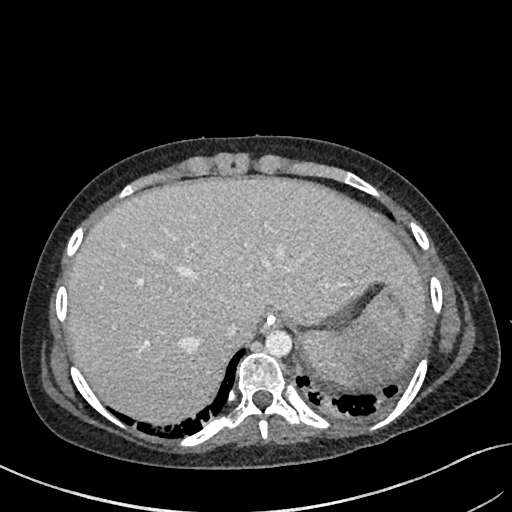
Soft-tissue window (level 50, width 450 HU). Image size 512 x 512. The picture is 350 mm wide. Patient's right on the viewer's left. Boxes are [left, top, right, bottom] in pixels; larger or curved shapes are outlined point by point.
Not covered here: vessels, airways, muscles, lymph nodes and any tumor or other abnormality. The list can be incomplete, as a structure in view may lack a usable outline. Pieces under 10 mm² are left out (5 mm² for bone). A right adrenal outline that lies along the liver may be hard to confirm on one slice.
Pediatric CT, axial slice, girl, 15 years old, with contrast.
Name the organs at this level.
Vertebral canal, right lung, left lung, esophagus, liver and spleen.
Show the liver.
Outline 244,177 288,178 327,187 365,209 398,237 417,265 426,296 423,328 412,355 398,371 405,315 392,290 378,282 345,308 316,324 297,321 273,306 265,307 252,338 230,357 213,398 182,421 153,423 104,405 79,372 67,331 69,273 87,234 111,208 140,194 188,182.
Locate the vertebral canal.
At [251, 389, 273, 407].
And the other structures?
Right lung: [122, 416, 131, 423]; outline 240,351 243,353 237,363 234,382 223,407 217,414 203,421 201,428 198,431 181,437 170,438 150,434 140,428 140,424 173,426 188,418 193,418 214,399 224,378 226,368 230,360
Left lung: [335, 394, 375, 415]; [384, 386, 395, 395]
Esophagus: [259, 306, 287, 335]
Spleen: outline 382,290 391,292 403,315 399,354 391,376 383,383 367,388 346,387 321,376 304,357 301,336 309,330 335,334 343,332
Bone: [55, 287, 66, 320]; outline 80,228 82,231 82,239 80,244 77,249 71,255 69,255 67,252 68,243 75,231; outline 73,367 78,371 105,411 122,424 123,427 113,422 99,412 81,394 72,378 71,369; [120, 186, 132, 197]; outline 255,353 265,353 277,362 284,382 280,395 293,410 296,409 287,393 290,385 303,402 328,425 320,428 301,420 298,423 291,423 281,414 275,412 267,414 265,411 271,405 273,395 270,391 260,389 251,397 253,404 260,411 259,414 251,413 233,427 225,425 198,444 182,445 184,439 199,432 211,421 222,417 227,418 241,403 243,395 239,387 239,368 248,356; [259, 420, 267, 438]; outline 348,173 356,176 371,186 377,192 377,195 374,195 347,183 345,179; outline 423,360 425,360 426,363 425,374 421,385 412,400 392,420 384,425 372,429 375,425 383,421 396,408 398,402 407,389 417,367; outline 412,223 419,227 425,234 428,240 428,246 426,249 418,243 413,234 411,227; [430, 277, 442, 312]
Body surface (skin): outline 240,136 294,136 351,148 390,167 429,201 471,260 495,319 500,349 499,368 492,384 482,395 438,419 376,445 322,461 264,469 172,469 131,463 74,445 55,434 42,421 24,383 20,332 40,255 65,209 96,176 129,156 181,140